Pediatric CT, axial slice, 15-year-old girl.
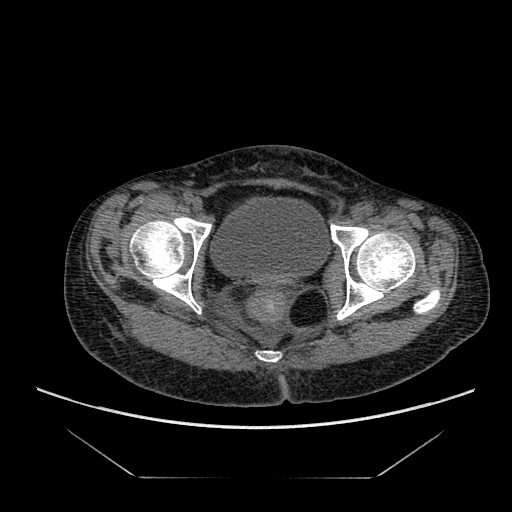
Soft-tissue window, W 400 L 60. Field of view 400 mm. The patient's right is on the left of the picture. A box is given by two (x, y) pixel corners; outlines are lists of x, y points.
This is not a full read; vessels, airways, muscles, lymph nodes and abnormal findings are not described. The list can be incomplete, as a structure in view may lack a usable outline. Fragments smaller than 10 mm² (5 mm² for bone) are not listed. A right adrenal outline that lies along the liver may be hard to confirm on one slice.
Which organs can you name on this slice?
Urinary bladder, rectum, uterus and cervix, right femoral head and left femoral head.
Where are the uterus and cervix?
Outline (274, 277) (293, 277) (295, 280) (295, 285) (290, 287) (280, 287) (265, 284) (257, 284) (251, 281) (253, 278).
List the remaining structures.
Urinary bladder: outline (259, 197) (292, 198) (317, 211) (330, 243) (329, 253) (320, 267) (304, 275) (263, 277) (236, 277) (216, 268) (210, 256) (210, 244) (218, 228) (228, 216)
Rectum: outline (259, 287) (269, 287) (283, 290) (286, 294) (284, 313) (280, 319) (273, 323) (258, 323) (250, 319) (244, 313) (243, 303) (246, 296) (252, 290)
Right femoral head: outline (153, 221) (170, 223) (178, 230) (182, 239) (183, 261) (181, 265) (174, 272) (162, 277) (149, 277) (141, 272) (136, 266) (130, 250) (130, 241) (134, 233) (144, 224)
Left femoral head: outline (381, 233) (391, 233) (402, 237) (409, 244) (414, 255) (414, 268) (411, 274) (403, 282) (388, 290) (380, 290) (367, 284) (357, 267) (358, 252) (362, 245) (370, 237); outline (434, 289) (437, 289) (439, 291) (439, 299) (435, 305) (427, 311) (420, 313) (415, 312) (413, 308) (414, 304) (425, 298)
Other bones: outline (192, 266) (193, 270) (191, 274) (189, 287) (191, 295) (200, 310) (199, 312) (183, 300) (156, 286) (153, 282) (155, 278) (169, 276) (175, 272) (180, 275) (185, 275); outline (182, 217) (210, 225) (209, 232) (201, 243) (195, 260) (194, 239) (192, 235) (189, 232) (183, 231) (181, 233) (173, 224) (177, 218); outline (259, 351) (279, 352) (281, 356) (275, 361) (268, 361) (261, 359) (257, 355); outline (332, 225) (359, 227) (364, 228) (367, 231) (367, 235) (369, 237) (360, 246) (356, 246) (351, 251) (347, 264) (347, 271) (349, 276) (356, 283) (359, 284) (364, 282) (383, 294) (380, 298) (359, 307) (341, 319) (338, 318) (338, 313) (346, 302) (348, 288) (342, 250) (332, 238) (330, 228)
Outer skin contour: outline (266, 144) (319, 152) (379, 184) (441, 206) (462, 219) (477, 239) (489, 283) (489, 307) (480, 328) (434, 366) (403, 383) (370, 395) (325, 403) (293, 402) (270, 407) (218, 407) (191, 403) (138, 387) (93, 357) (74, 333) (64, 301) (66, 251) (74, 226) (84, 210) (103, 194) (145, 174) (184, 166) (238, 148)